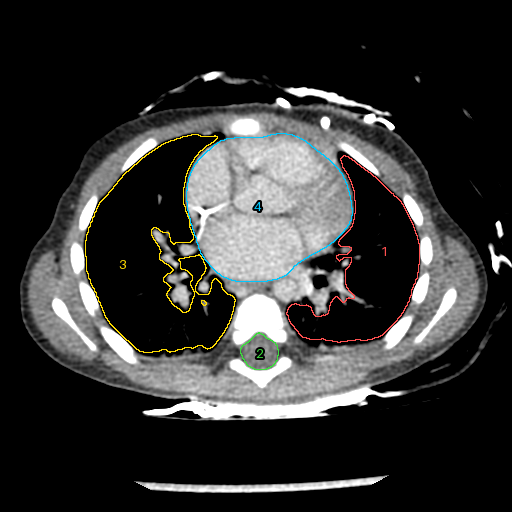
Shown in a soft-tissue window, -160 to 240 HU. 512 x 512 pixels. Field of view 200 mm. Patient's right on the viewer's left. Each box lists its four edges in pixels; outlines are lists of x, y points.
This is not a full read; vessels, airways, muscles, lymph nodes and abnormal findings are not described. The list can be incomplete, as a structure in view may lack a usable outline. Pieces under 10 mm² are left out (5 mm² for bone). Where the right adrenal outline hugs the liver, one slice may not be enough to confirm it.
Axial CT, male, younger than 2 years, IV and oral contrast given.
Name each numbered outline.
1: left lung
2: spinal canal
3: right lung
4: heart
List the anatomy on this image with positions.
Right lung: outline (191, 134) (217, 136) (194, 158) (185, 177) (183, 203) (193, 239) (173, 244) (167, 232) (155, 227) (151, 234) (161, 251) (159, 258) (173, 269) (163, 280) (171, 287) (166, 294) (175, 306) (187, 311) (194, 295) (190, 285) (192, 276) (180, 268) (178, 259) (199, 254) (206, 268) (195, 290) (199, 294) (207, 294) (212, 280) (216, 278) (222, 288) (234, 297) (233, 311) (224, 332) (210, 348) (198, 345) (170, 352) (165, 349) (143, 352) (126, 340) (104, 315) (86, 271) (86, 234) (99, 202) (126, 171) (161, 144)
Heart: outline (276, 133) (292, 134) (305, 140) (339, 169) (350, 195) (351, 220) (333, 242) (299, 262) (286, 275) (267, 281) (231, 280) (217, 273) (200, 253) (187, 210) (188, 177) (197, 160) (220, 140)
Spinal canal: outline (258, 332) (275, 342) (278, 349) (277, 360) (272, 366) (266, 369) (254, 369) (248, 366) (240, 353) (241, 346)
Esophagus: left=249, top=283, right=268, bottom=293
Left lung: outline (343, 155) (375, 176) (403, 204) (419, 243) (417, 278) (403, 312) (382, 335) (340, 342) (309, 339) (302, 337) (290, 323) (286, 312) (291, 304) (306, 304) (316, 316) (320, 316) (328, 312) (335, 296) (343, 302) (354, 297) (345, 284) (345, 269) (351, 258) (344, 257) (339, 261) (336, 258) (336, 255) (346, 254) (351, 249) (340, 246) (338, 241) (352, 225) (355, 212) (354, 191) (340, 160)
Bones: outline (55, 298) (58, 298) (64, 303) (70, 317) (78, 329) (94, 344) (94, 350) (92, 350) (80, 335) (54, 311) (52, 307) (52, 301); left=70, top=243, right=84, bottom=273; left=79, top=196, right=97, bottom=230; left=79, top=282, right=98, bottom=315; left=101, top=327, right=136, bottom=363; outline (150, 138) (155, 141) (155, 145) (127, 168) (122, 169) (126, 160) (136, 149); outline (282, 357) (288, 358) (291, 362) (290, 365) (286, 369) (274, 376) (261, 388) (250, 378) (236, 371) (230, 366) (230, 362) (232, 360) (238, 359) (250, 369) (258, 371) (269, 370); left=233, top=120, right=257, bottom=134; outline (254, 294) (263, 295) (272, 299) (276, 303) (281, 313) (283, 322) (282, 329) (286, 334) (284, 341) (274, 341) (263, 331) (256, 331) (242, 343) (237, 344) (234, 341) (233, 333) (236, 330) (234, 322) (238, 308) (245, 299); outline (342, 143) (351, 146) (359, 152) (374, 166) (378, 172) (376, 174) (360, 163) (341, 147) (340, 145); left=385, top=316, right=411, bottom=348; left=404, top=195, right=423, bottom=225; left=412, top=273, right=429, bottom=303; outline (451, 288) (453, 288) (456, 292) (454, 302) (429, 329) (421, 341) (416, 342) (416, 337) (432, 320) (440, 307) (444, 295); left=420, top=237, right=432, bottom=264
Skin surface: outline (254, 102) (283, 107) (324, 102) (342, 104) (360, 114) (366, 122) (381, 124) (398, 134) (418, 156) (441, 205) (467, 234) (481, 258) (487, 277) (487, 293) (475, 322) (446, 351) (403, 375) (370, 387) (283, 404) (213, 404) (194, 396) (180, 399) (155, 397) (108, 385) (55, 361) (36, 343) (24, 324) (20, 310) (20, 283) (30, 252) (48, 229) (58, 202) (88, 149) (143, 110)